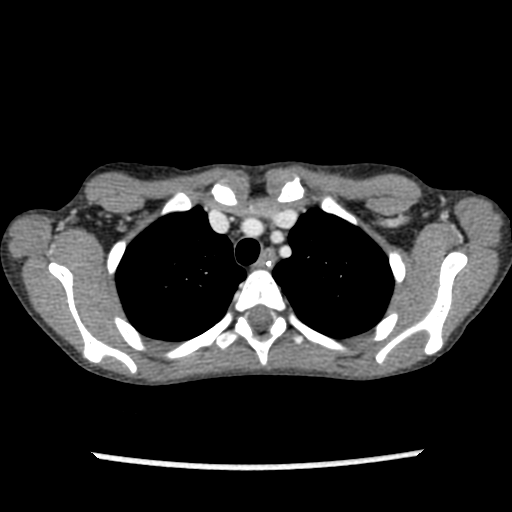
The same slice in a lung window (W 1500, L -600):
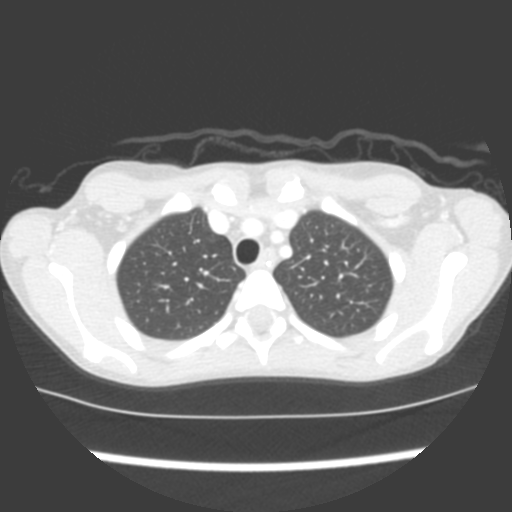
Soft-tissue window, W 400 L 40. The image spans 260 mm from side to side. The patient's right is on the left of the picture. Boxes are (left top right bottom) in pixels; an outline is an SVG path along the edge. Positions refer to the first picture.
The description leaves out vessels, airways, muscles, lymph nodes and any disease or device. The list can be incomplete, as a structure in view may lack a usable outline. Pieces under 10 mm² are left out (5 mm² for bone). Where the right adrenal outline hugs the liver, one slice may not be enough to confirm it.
Pediatric CT, axial slice, 9-year-old female, IV and oral contrast given.
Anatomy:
| Organ or tissue | Where |
|---|---|
| Right lung | outline M196 206L206 213L211 229L226 236L234 247L241 240L251 238L258 243L259 253L244 268L245 277L237 285L218 321L188 339H156L141 333L126 315L116 287V271L128 245L147 227L163 216L186 212Z |
| Vertebral canal | (247 304 272 330) |
| Esophagus | (257 247 275 269) |
| Left lung | outline M312 207L362 229L387 257L394 280L393 292L380 320L363 333L339 339L308 326L298 318L272 275L274 266L292 253L287 240L290 229L299 216Z |
| Bone | outline M52 262L65 267L72 275V294L74 306L83 326L98 341L127 355L136 367L134 372L131 371L121 360L112 355L105 354L98 362H94L85 356V344L76 321L69 309L65 288L63 284L49 270V265Z; (108 242 125 272); outline M116 318L123 320L135 330L142 345L141 349H136L124 339L115 323Z; (163 193 190 212); outline M228 314L230 315V320L228 324L219 333V335L220 336L223 334H233L235 338L225 347H221L214 339L211 343L207 345H202L184 356L170 357L168 355L170 352L184 343L203 334L212 328Z; (212 184 234 204); outline M240 317L245 319L251 330V336L259 342H265L272 337L270 330L277 318L280 317L284 320L285 328L269 346L267 350V357L265 363L261 362L256 350L247 339L235 330V326Z; (236 270 283 310); (278 178 303 202); outline M292 316L311 330L325 336L338 344L341 347V349L329 348L309 339L292 323Z; (322 198 355 223); (375 314 397 340); outline M453 252L462 253L467 258V261L453 279L450 307L441 328V346L434 352L427 353L425 347L430 338V334L426 329H419L399 341L385 355L383 360L378 362L376 356L384 347L403 332L422 321L430 312L437 298L441 265L445 258Z; (390 253 405 281) |
| Body surface (skin) | outline M280 161L386 164L402 168L433 186L481 194L510 218V274L456 342L437 359L413 371L369 380L249 375L166 385L126 383L83 368L39 327L1 275V231L24 212L63 204L92 172L104 165L134 162L197 167Z |